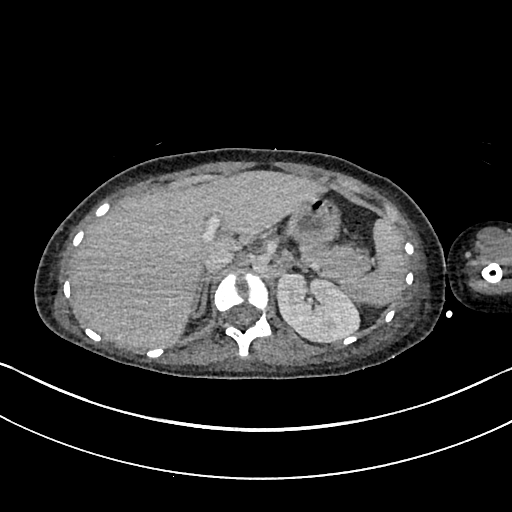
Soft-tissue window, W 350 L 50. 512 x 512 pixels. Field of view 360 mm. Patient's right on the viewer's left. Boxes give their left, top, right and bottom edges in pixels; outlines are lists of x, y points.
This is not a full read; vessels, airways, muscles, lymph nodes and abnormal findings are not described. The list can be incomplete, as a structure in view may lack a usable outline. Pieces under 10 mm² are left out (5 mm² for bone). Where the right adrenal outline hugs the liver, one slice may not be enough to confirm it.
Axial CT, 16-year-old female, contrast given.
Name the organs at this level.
Liver, right adrenal gland, spinal canal, left kidney, left adrenal gland, stomach, pancreas and spleen.
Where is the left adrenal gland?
At left=280, top=257, right=294, bottom=266.
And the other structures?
- Liver: outline (249, 171) (299, 176) (328, 189) (265, 228) (244, 247) (213, 251) (206, 257) (191, 300) (185, 331) (174, 345) (146, 349) (122, 347) (106, 341) (82, 321) (72, 304) (69, 270) (81, 241) (100, 219) (138, 196) (190, 187)
- Right adrenal gland: outline (200, 282) (206, 282) (208, 285) (207, 300) (203, 316) (194, 318) (191, 316) (191, 309) with a hole (203, 288) (204, 292) (202, 303) (199, 310) (195, 313) (194, 312) (198, 304) (200, 292)
- Spinal canal: left=227, top=304, right=260, bottom=328
- Left kidney: outline (287, 274) (303, 276) (306, 283) (303, 297) (313, 311) (321, 304) (310, 292) (311, 281) (323, 279) (337, 286) (358, 312) (357, 329) (341, 339) (330, 342) (313, 341) (298, 333) (284, 319) (277, 302) (278, 282)
- Stomach: left=286, top=197, right=341, bottom=252
- Pancreas: left=301, top=245, right=371, bottom=283
- Spleen: outline (379, 219) (391, 227) (399, 243) (403, 259) (403, 280) (396, 298) (383, 305) (371, 305) (355, 301) (342, 286) (355, 282) (376, 269) (377, 253) (374, 241) (374, 223)
- Bones: left=63, top=282, right=70, bottom=297; left=73, top=232, right=83, bottom=245; left=85, top=329, right=100, bottom=340; left=96, top=204, right=108, bottom=215; left=147, top=349, right=162, bottom=357; outline (230, 274) (232, 274) (235, 277) (233, 285) (237, 295) (242, 300) (239, 303) (234, 304) (222, 311) (218, 309) (215, 304) (215, 294) (222, 281); outline (263, 314) (265, 315) (265, 320) (270, 329) (269, 334) (255, 337) (247, 347) (247, 354) (241, 355) (238, 343) (230, 335) (226, 333) (226, 329) (229, 327) (233, 327) (242, 334) (244, 334) (248, 329) (256, 324) (256, 322); left=246, top=274, right=267, bottom=308; left=344, top=336, right=355, bottom=344; left=386, top=311, right=393, bottom=321; left=405, top=244, right=412, bottom=253; left=406, top=273, right=412, bottom=283; left=481, top=263, right=502, bottom=282
- Skin surface: outline (217, 148) (317, 152) (341, 158) (383, 176) (419, 207) (437, 234) (446, 257) (453, 241) (469, 227) (491, 220) (510, 222) (511, 312) (487, 313) (472, 309) (455, 297) (448, 284) (444, 288) (444, 309) (440, 317) (423, 339) (405, 351) (353, 373) (293, 379) (212, 379) (164, 375) (108, 359) (53, 332) (38, 312) (34, 287) (44, 250) (62, 221) (95, 189) (136, 164) (161, 156)